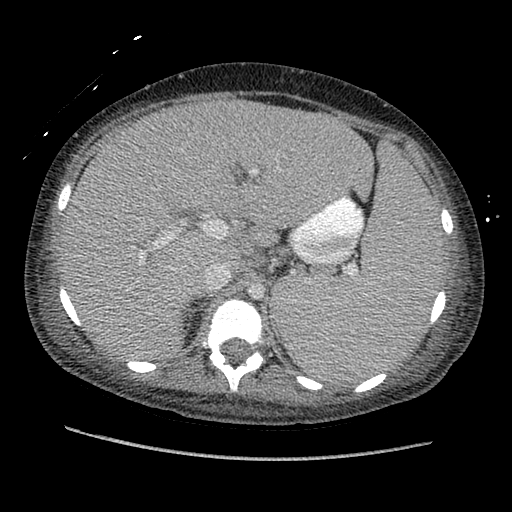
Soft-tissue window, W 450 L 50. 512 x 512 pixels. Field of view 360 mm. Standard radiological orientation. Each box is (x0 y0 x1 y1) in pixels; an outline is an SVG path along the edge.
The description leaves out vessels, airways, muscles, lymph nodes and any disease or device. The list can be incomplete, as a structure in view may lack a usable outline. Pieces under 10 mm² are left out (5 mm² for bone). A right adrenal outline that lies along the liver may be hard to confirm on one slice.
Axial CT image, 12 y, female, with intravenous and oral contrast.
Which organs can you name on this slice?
Liver, vertebral canal, spleen and stomach.
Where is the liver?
Outline M228 98L280 108L326 112L337 117L373 153L374 175L369 199L365 204L354 194L341 192L285 229L259 255L241 264L215 263L207 267L203 272L201 292L187 309L183 344L175 353L154 358L117 355L101 346L91 335L65 284L63 232L78 182L98 150L135 120L175 104Z.
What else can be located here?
- Vertebral canal: outline M232 337L241 338L245 340L250 346L249 355L246 359L239 363L230 362L223 356L220 351L221 344L225 340Z
- Spleen: outline M383 139L391 141L412 165L435 205L441 237V276L429 320L398 361L364 380L339 381L307 373L286 351L272 323L270 294L276 282L285 276L353 277L359 273L361 243L375 191V148Z
- Stomach: outline M343 194L351 197L365 213V225L356 249L346 261L336 267L315 266L303 262L288 244L289 232Z
- Bone: (58 185 70 209); outline M62 289L65 290L74 307L80 322L79 325L74 322L69 316L61 302L60 291Z; outline M130 361H145L153 364L155 368L146 372H137L128 366V363Z; outline M230 300H240L252 306L261 320L260 337L258 338L260 341L250 343L235 336L224 337L219 342V353L224 359L223 363L227 364L232 370H239L246 364V360L256 352L262 357V361L257 368L245 373L239 379L235 390L230 387L224 373L210 359L211 348L207 343L205 345L203 343L208 340L212 319L218 307Z; outline M298 376H303L312 379L321 384V387L315 390L307 388L297 380Z; outline M382 373L385 374V377L377 385L364 391L355 390L362 382Z; outline M442 291L445 296L444 307L437 318L432 322V308L439 292Z; outline M443 210H446L451 218L452 228L449 233L443 228L441 222V214Z
- Body surface (skin): outline M228 62H261L310 70L376 94L410 118L434 142L459 178L479 229L483 256V303L469 344L443 377L425 393L370 413L327 423L237 425L202 421L146 407L99 389L63 369L38 339L26 306L24 266L40 189L62 146L85 122L117 100L174 74Z